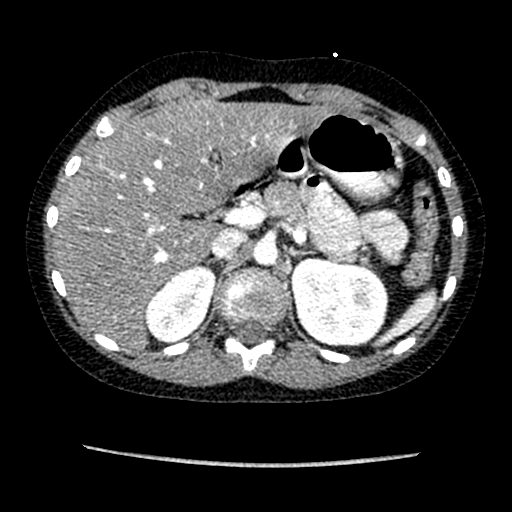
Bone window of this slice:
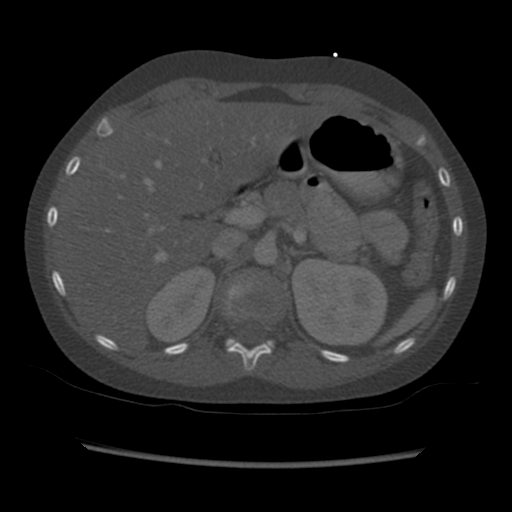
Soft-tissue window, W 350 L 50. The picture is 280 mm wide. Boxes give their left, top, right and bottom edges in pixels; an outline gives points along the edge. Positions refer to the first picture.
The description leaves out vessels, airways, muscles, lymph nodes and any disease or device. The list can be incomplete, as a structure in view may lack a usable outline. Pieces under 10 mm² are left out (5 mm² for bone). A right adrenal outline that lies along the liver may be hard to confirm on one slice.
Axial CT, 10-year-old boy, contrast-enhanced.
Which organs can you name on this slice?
Liver, right kidney, duodenum, vertebral canal, pancreas, stomach, left kidney, small bowel, spleen and large bowel.
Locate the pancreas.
At left=264, top=181, right=306, bottom=223; left=326, top=250, right=368, bottom=264.
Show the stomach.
Outline (333, 113) (347, 114) (376, 126) (398, 146) (404, 163) (403, 174) (398, 185) (385, 197) (367, 203) (356, 201) (315, 166) (294, 178) (281, 177) (274, 171) (274, 158) (288, 140) (305, 135).
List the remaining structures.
- Liver: outline (193, 100) (309, 105) (329, 109) (302, 131) (288, 136) (267, 164) (222, 202) (196, 215) (223, 227) (212, 238) (204, 258) (175, 272) (151, 292) (142, 312) (145, 349) (131, 350) (86, 327) (69, 303) (53, 249) (53, 237) (60, 220) (60, 194) (94, 144) (162, 108)
- Right kidney: outline (197, 266) (208, 268) (214, 276) (213, 290) (203, 319) (194, 330) (177, 341) (166, 342) (157, 339) (150, 332) (146, 322) (148, 303) (171, 278) (184, 270)
- Duodenum: left=232, top=178, right=261, bottom=199
- Vertebral canal: left=235, top=323, right=263, bottom=343
- Left kidney: outline (307, 258) (360, 266) (381, 280) (387, 295) (387, 308) (381, 327) (369, 340) (355, 345) (336, 345) (320, 341) (306, 332) (298, 317) (291, 278) (296, 265)
- Small bowel: outline (312, 173) (323, 177) (357, 215) (377, 209) (394, 212) (409, 230) (402, 260) (397, 264) (386, 261) (369, 241) (353, 250) (325, 249) (317, 245) (310, 232) (309, 214) (300, 193) (302, 180)
- Spleen: outline (430, 288) (433, 288) (435, 292) (435, 301) (430, 311) (419, 321) (392, 340) (383, 345) (374, 345) (374, 343) (398, 321) (411, 304)
- Large bowel: outline (418, 180) (426, 181) (433, 190) (439, 219) (439, 232) (433, 252) (430, 277) (424, 285) (411, 288) (403, 285) (401, 272) (410, 257) (415, 241) (413, 187)
- Bone: left=47, top=206, right=58, bottom=226; left=52, top=271, right=65, bottom=295; left=65, top=156, right=80, bottom=175; left=95, top=334, right=117, bottom=349; left=96, top=117, right=113, bottom=136; left=164, top=342, right=188, bottom=354; left=224, top=304, right=230, bottom=310; outline (230, 338) (239, 342) (248, 350) (251, 350) (268, 340) (271, 340) (273, 345) (271, 348) (271, 352) (269, 354) (262, 354) (257, 359) (256, 364) (253, 368) (247, 370) (244, 368) (244, 363) (239, 353) (227, 351) (226, 342); left=228, top=286, right=242, bottom=298; left=260, top=296, right=276, bottom=317; left=320, top=350, right=348, bottom=362; left=393, top=337, right=414, bottom=353; left=416, top=135, right=425, bottom=145; left=438, top=167, right=450, bottom=186; left=443, top=276, right=455, bottom=299; left=452, top=216, right=463, bottom=235
- Body surface (skin): outline (188, 51) (225, 52) (267, 59) (337, 56) (362, 62) (403, 83) (436, 118) (477, 187) (485, 219) (485, 248) (477, 290) (461, 327) (441, 357) (420, 376) (376, 395) (332, 401) (201, 403) (121, 391) (87, 374) (59, 347) (36, 302) (26, 263) (26, 219) (38, 177) (62, 138) (112, 85) (151, 60)